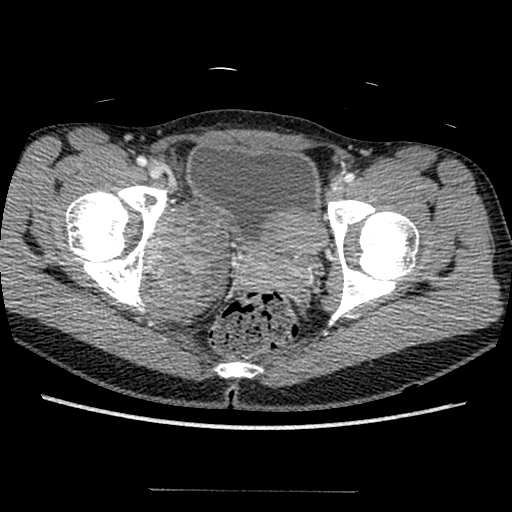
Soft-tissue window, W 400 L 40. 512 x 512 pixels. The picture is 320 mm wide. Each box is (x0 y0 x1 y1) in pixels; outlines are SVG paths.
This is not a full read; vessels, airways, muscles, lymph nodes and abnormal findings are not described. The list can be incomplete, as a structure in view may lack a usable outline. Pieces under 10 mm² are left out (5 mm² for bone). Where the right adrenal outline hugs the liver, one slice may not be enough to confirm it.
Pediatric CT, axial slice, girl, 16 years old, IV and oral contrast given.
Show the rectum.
Outline M255 288H271L287 298L298 321L297 336L291 342L253 359L226 360L216 357L208 343V334L216 316L239 294Z.
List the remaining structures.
Upper right femur: outline M94 192L106 193L116 198L128 215V222L122 232L124 241L122 249L117 255L103 260L87 259L76 253L70 246L67 228L69 206L80 196Z
Bladder: outline M200 144L302 154L317 172V212L314 215L297 211L276 213L270 218L260 244L242 242L233 220L198 198L190 188L186 173L188 158Z
Uterus with cervix: outline M289 215L305 218L312 229L311 239L299 252L307 269L304 283L294 291L274 286L244 285L238 277L243 259L249 254L267 248L271 243L272 226L280 218Z
Large bowel: (292 292 306 317)
Upper left femur: outline M385 212L405 217L414 226L417 235L413 265L406 273L390 279L375 277L362 267L360 264L361 249L358 244V236L364 223L370 217Z
Remaining bones: outline M136 185L166 191L165 206L143 248L145 271L141 274L137 286L143 314L135 312L124 301L118 300L105 291L84 269L86 261H103L111 258L115 260L126 256L138 245L143 233L142 213L118 195L121 189Z; (216 360 262 377); outline M341 200L361 201L374 208L372 213L359 221L347 224L342 245L345 264L351 270L361 272L367 276L370 275L382 280L391 279L395 282V286L389 293L354 306L330 323L332 316L340 305L344 280L334 231L328 217V204L332 201Z
Body surface (skin): outline M231 108L296 116L361 140L430 144L457 152L476 164L491 183L510 225V298L492 346L444 375L389 397L348 407L305 412L199 409L155 403L97 385L23 346L12 331L1 298L0 229L1 213L12 178L30 137L41 128L56 124L97 122L152 126L198 112Z